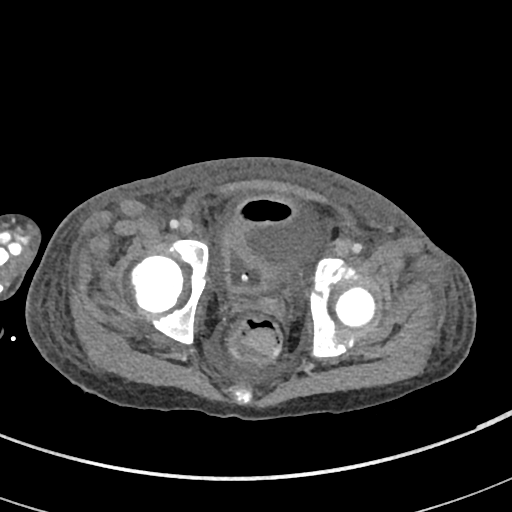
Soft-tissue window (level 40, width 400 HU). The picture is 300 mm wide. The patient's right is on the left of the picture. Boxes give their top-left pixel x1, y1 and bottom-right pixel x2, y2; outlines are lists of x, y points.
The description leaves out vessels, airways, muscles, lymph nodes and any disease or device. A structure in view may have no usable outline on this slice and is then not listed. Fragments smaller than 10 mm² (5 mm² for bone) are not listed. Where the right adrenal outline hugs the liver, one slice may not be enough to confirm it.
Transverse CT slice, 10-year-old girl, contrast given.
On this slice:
| Label | Position |
|---|---|
| Right femoral head | outline [151, 255, 162, 255, 171, 258, 177, 263, 183, 274, 183, 285, 178, 301, 171, 309, 162, 313, 152, 313, 139, 307, 131, 284, 132, 268, 140, 260] |
| Urinary bladder | outline [263, 194, 290, 198, 297, 206, 298, 215, 291, 223, 250, 231, 247, 235, 247, 247, 269, 262, 288, 262, 291, 269, 279, 284, 264, 293, 232, 297, 226, 287, 221, 245, 223, 233, 240, 202] |
| Rectum | x1=226 y1=314 x2=282 y2=368 |
| Uterus and cervix | x1=256 y1=296 x2=280 y2=318 |
| Left femoral head | x1=336 y1=287 x2=375 y2=327 |
| Other bones | x1=0 y1=248 x2=8 y2=264; x1=1 y1=233 x2=9 y2=241; x1=8 y1=243 x2=21 y2=254; outline [179, 240, 195, 240, 207, 247, 206, 269, 203, 275, 205, 283, 195, 307, 193, 315, 193, 336, 190, 343, 181, 342, 166, 335, 154, 324, 155, 320, 158, 321, 160, 318, 182, 309, 192, 293, 193, 267, 185, 261, 175, 249, 170, 250]; x1=237 y1=392 x2=249 y2=401; outline [325, 258, 342, 260, 354, 271, 353, 277, 349, 279, 342, 277, 328, 285, 329, 290, 325, 307, 334, 325, 332, 340, 335, 347, 341, 344, 345, 348, 343, 352, 334, 356, 317, 356, 314, 354, 314, 321, 310, 298, 315, 289, 315, 274, 318, 264] |
| Skin surface | outline [246, 156, 285, 158, 313, 164, 371, 188, 399, 207, 461, 266, 473, 290, 476, 323, 467, 355, 449, 376, 388, 403, 358, 411, 248, 421, 187, 409, 138, 409, 117, 405, 77, 388, 41, 355, 28, 333, 22, 297, 0, 297, 1, 214, 24, 216, 48, 233, 77, 206, 115, 186, 188, 164] |